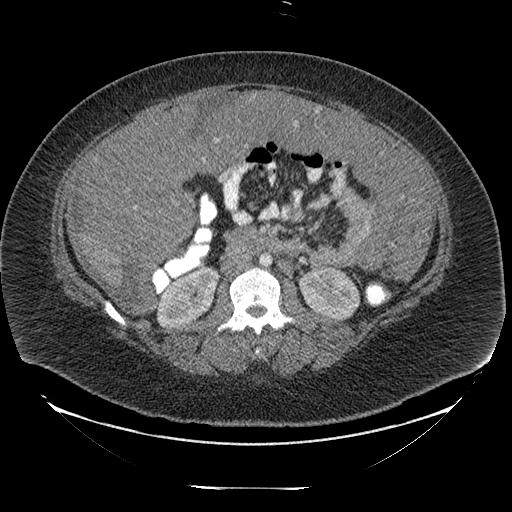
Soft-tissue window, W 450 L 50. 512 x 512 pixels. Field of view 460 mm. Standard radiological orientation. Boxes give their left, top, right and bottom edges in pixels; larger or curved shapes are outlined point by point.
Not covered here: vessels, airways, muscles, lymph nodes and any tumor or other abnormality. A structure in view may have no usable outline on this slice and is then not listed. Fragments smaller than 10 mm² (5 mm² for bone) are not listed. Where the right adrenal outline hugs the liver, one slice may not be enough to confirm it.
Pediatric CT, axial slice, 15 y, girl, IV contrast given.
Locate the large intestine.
Outline (204, 189) (213, 195) (217, 204) (216, 217) (210, 224) (213, 236) (209, 245) (209, 255) (200, 266) (181, 273) (167, 283) (161, 291) (155, 293) (150, 278) (162, 268) (168, 259) (181, 253) (192, 239) (199, 219) (200, 208) (198, 197); left=365, top=280, right=394, bottom=306.
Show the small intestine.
Outline (271, 135) (280, 145) (276, 155) (275, 186) (269, 185) (263, 169) (248, 171) (240, 186) (242, 208) (256, 216) (271, 199) (279, 204) (283, 198) (289, 202) (292, 191) (297, 187) (304, 189) (307, 200) (331, 187) (334, 180) (325, 171) (315, 184) (307, 183) (304, 166) (291, 160) (288, 156) (291, 151) (315, 149) (331, 160) (344, 160) (348, 164) (347, 183) (371, 202) (373, 229) (370, 241) (351, 265) (323, 263) (310, 267) (308, 256) (301, 252) (294, 257) (288, 244) (296, 237) (315, 250) (326, 245) (339, 246) (346, 235) (347, 219) (335, 203) (328, 204) (305, 222) (235, 223) (232, 220) (217, 177) (255, 144) (263, 143).
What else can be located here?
Liver: outline (81, 226) (115, 253) (122, 271) (122, 279) (119, 286) (111, 286) (106, 283) (85, 259) (81, 252) (77, 237) (77, 230)
Right kidney: outline (203, 267) (214, 268) (219, 278) (208, 309) (185, 325) (173, 328) (161, 326) (157, 320) (157, 310) (166, 288) (176, 279)
Duodenum: outline (247, 224) (254, 224) (257, 229) (266, 237) (285, 244) (289, 252) (287, 254) (283, 254) (264, 248) (255, 247) (246, 243) (230, 240) (226, 236) (228, 231)
Spinal canal: left=246, top=304, right=266, bottom=318
Left kidney: left=299, top=266, right=359, bottom=320
Bones: outline (107, 302) (123, 319) (123, 323) (116, 320) (109, 314) (106, 310); outline (257, 268) (267, 272) (277, 280) (280, 287) (278, 307) (280, 312) (285, 317) (291, 318) (291, 320) (286, 321) (277, 328) (266, 323) (262, 326) (259, 333) (249, 325) (243, 329) (234, 330) (227, 326) (219, 330) (234, 312) (234, 305) (230, 295) (232, 283) (238, 276) with a hole (257, 303) (265, 306) (267, 310) (262, 316) (255, 318) (248, 314) (246, 309) (250, 305)
Skin surface: outline (230, 50) (300, 52) (360, 68) (410, 95) (448, 131) (489, 196) (502, 252) (506, 298) (504, 317) (494, 349) (479, 371) (381, 413) (353, 421) (315, 427) (211, 427) (134, 413) (107, 403) (23, 359) (3, 300) (0, 239) (2, 219) (10, 197) (39, 144) (79, 102) (122, 76) (183, 56)